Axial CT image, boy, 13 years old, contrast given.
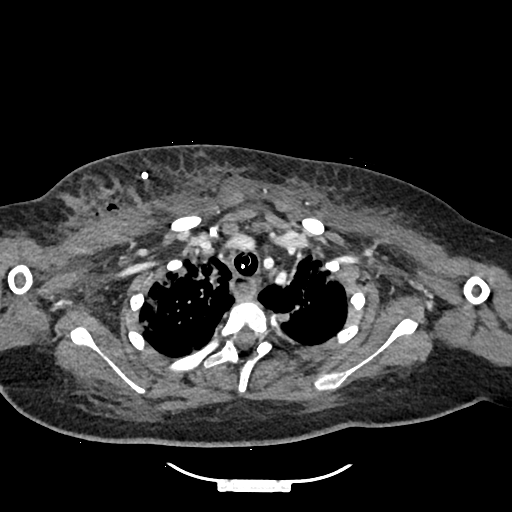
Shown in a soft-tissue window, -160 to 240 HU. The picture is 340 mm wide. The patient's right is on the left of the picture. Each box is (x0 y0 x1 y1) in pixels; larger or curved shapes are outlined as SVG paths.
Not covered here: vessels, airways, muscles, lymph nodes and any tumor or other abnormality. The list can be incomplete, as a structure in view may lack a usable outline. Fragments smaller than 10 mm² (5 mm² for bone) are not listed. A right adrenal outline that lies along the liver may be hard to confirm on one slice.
Structures:
Vertebral canal: (236 330 254 348). Right lung at outline M212 258L222 263L231 274L227 280V292L232 303L222 314L205 344L198 348L192 347L183 355L171 356L160 352L144 336L149 326L145 319L140 318L145 304L154 311L158 307L157 301L148 293L150 289L155 284L170 288L176 281L172 278L174 275L176 279L184 278L189 272L187 264L196 269V274L191 277L193 280H204L206 276L202 267L207 266Z with a hole M213 266L221 276L220 285L215 289L206 277Z. The left lung is at outline M309 256L320 262L319 269L328 281L342 286L347 309L345 321L334 335L320 343L303 344L290 337L282 328L290 314L265 307L258 296L264 288L272 284L282 287L288 285L296 273L298 264Z. The esophagus is at (233 276 257 300). Bone: (8 265 32 294); outline M78 327L84 328L91 336L97 348L130 381L140 388H142L144 390L143 392L140 393L135 390L112 367L108 361L104 359L93 348L85 344L75 343L72 340L70 333Z; (128 331 143 349); (130 294 143 310); (167 260 181 270); (171 216 200 232); outline M213 342L216 343L214 348L195 366L185 370H177L171 367L176 361L199 352Z; outline M228 341H230L233 344L237 352L236 361L234 362L231 360H226L216 366L207 367L204 364L206 360L210 356L220 352L225 346L226 342Z; (222 302 265 335); outline M262 342H267L271 347L267 352L254 362L249 372L245 389L243 391H240L239 385L242 370L248 361L253 360L258 355L257 348Z; (302 218 323 234); outline M405 319H410L417 324L415 329L410 334H402L395 338L381 351H379L374 356L347 375L337 386L319 389L315 385V383L320 378L326 375L342 373L344 375L348 370L366 360L387 341L399 323Z; (325 260 339 271); (338 325 357 343); (350 292 364 310); (464 276 489 304). Body surface (skin) at outline M182 144L235 146L362 166L416 186L469 220L510 236L511 406L481 402L416 423L349 427L288 443L241 447L92 441L54 431L19 412L0 394V207L36 198L72 171L95 160L137 149Z.